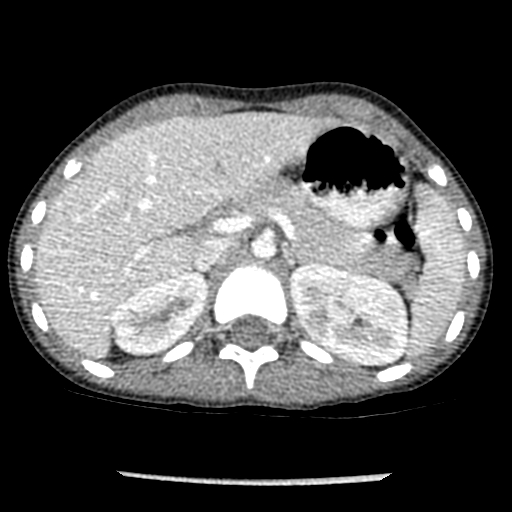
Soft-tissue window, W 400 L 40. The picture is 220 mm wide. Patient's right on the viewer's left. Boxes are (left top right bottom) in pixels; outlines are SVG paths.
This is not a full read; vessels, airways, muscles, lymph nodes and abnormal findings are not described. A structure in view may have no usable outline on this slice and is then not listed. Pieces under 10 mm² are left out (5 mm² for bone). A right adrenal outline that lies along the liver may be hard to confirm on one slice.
CT, axial slice, 4-year-old girl, with intravenous and oral contrast.
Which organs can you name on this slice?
Liver, right kidney, pancreas, spinal canal, left kidney, stomach, large intestine and spleen.
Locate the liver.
Outline M243 112H281L303 117L334 115L342 121L314 133L288 165L212 210L204 218L195 238L189 269L154 281L117 302L108 315L110 346L104 357H89L72 348L48 319L36 279L38 242L56 197L104 146L131 130L179 116Z.
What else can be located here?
Right kidney: outline M187 273L200 274L207 285L205 303L192 325L178 340L157 353L134 355L123 351L116 341L112 325L113 310L141 290Z
Pancreas: outline M277 176L289 180L315 209L343 228L392 257L413 262L416 266L414 276L409 281L397 282L365 267L312 261L306 255L292 218L285 210L270 203H258L246 214H227V206L232 201Z
Spinal canal: outline M247 317H255L262 320L269 331L267 339L261 345L255 348L247 347L241 344L236 337V323L239 320Z
Left kidney: outline M311 266L350 269L371 275L395 288L406 315V339L402 352L385 363L372 365L356 363L317 345L305 333L290 291V280L295 272Z
Stomach: outline M346 124L372 128L385 134L394 141L407 161V200L399 214L380 227L352 225L331 214L309 195L297 174V165L307 143L324 130Z
Large intestine: outline M407 208L413 209L415 213L413 233L422 252V256L419 259H414L389 251L374 242L369 236L371 230L387 227L393 224Z
Spleen: outline M416 181L431 186L449 205L461 234L466 272L447 327L427 350L412 358L410 325L426 259L418 236L414 203Z
Bones: (20 244 32 270); (31 201 46 224); (32 304 47 330); (64 160 81 178); (82 360 113 377); (164 342 192 361); outline M241 267L253 272H270L278 279L286 308V315L280 323L252 313H244L224 322L216 319L214 305L218 290L224 280Z; outline M229 344L236 345L252 353L263 346H269L277 353L278 356L274 360L265 361L258 366L254 375L252 386L249 388L247 386L245 372L241 364L234 359L221 358L219 356L220 352Z; (302 341 331 363); (380 363 411 381); (428 165 446 185); (446 312 463 341); (457 208 471 230); (467 251 479 277)
Skin surface: outline M318 81L354 84L390 100L443 152L473 194L489 233L493 271L485 314L462 354L435 378L415 389L353 404L303 411L263 407L205 408L131 401L80 387L52 368L31 344L16 315L8 282L7 250L24 200L54 158L109 108L148 88L180 82L264 87Z